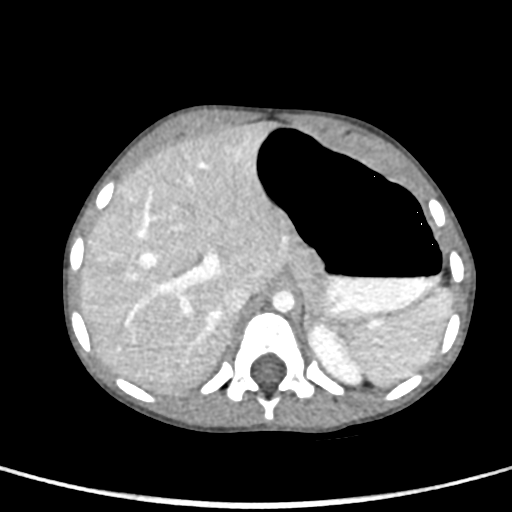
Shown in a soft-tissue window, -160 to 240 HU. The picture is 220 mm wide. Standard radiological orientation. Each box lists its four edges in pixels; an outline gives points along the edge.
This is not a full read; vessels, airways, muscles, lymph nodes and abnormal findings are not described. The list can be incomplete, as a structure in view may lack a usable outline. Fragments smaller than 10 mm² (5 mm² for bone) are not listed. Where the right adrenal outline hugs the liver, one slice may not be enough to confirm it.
Axial CT image, 3 y, female, contrast given.
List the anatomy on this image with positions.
[{"structure": "spinal canal", "location": ["outline (268, 353) (272, 353) (279, 356) (283, 360) (286, 369) (285, 375) (281, 381) (272, 386) (265, 386) (256, 382) (252, 376) (251, 371) (253, 362) (259, 356)"]},
{"structure": "liver", "location": ["outline (264, 120) (277, 123) (266, 128) (257, 139) (251, 155) (251, 170) (259, 194) (291, 232) (285, 267) (270, 284) (254, 293) (243, 305) (218, 363) (198, 388) (190, 391) (163, 389) (119, 375) (94, 351) (82, 313) (82, 260) (90, 230) (108, 207) (122, 177) (144, 158) (189, 138)"]},
{"structure": "spleen", "location": ["outline (442, 288) (451, 293) (452, 308) (431, 358) (418, 371) (397, 383) (383, 388) (374, 385) (349, 351) (347, 338) (398, 316)"]},
{"structure": "stomach", "location": ["outline (281, 124) (312, 132) (327, 143) (355, 154) (398, 178) (416, 192) (437, 230) (446, 255) (442, 279) (430, 293) (399, 311) (373, 317) (357, 325) (337, 327) (322, 319) (314, 264) (287, 220) (265, 199) (254, 172) (254, 154) (259, 141) (271, 127)"]},
{"structure": "pancreas", "location": ["outline (290, 242) (294, 243) (301, 248) (305, 252) (309, 261) (311, 269) (311, 289) (309, 293) (303, 291) (292, 271) (289, 253)"]},
{"structure": "left adrenal gland", "location": ["left=304, top=302, right=309, bottom=330"]},
{"structure": "left kidney", "location": ["outline (318, 324) (326, 326) (339, 337) (362, 374) (360, 383) (356, 385) (342, 383) (329, 375) (320, 365) (307, 339) (307, 334) (310, 328)"]},
{"structure": "skeleton", "location": ["left=70, top=241, right=83, bottom=267", "left=72, top=315, right=89, bottom=348", "left=97, top=185, right=112, bottom=206", "left=119, top=380, right=149, bottom=400", "outline (260, 314) (274, 314) (282, 318) (291, 329) (303, 362) (306, 365) (315, 364) (338, 385) (340, 391) (332, 393) (316, 385) (308, 396) (303, 397) (283, 389) (281, 383) (287, 372) (286, 365) (277, 354) (266, 352) (258, 356) (250, 367) (255, 387) (245, 391) (238, 399) (230, 397) (229, 385) (226, 382) (215, 390) (206, 392) (205, 385) (221, 367) (236, 359) (247, 325)", "left=263, top=400, right=275, bottom=416", "left=389, top=376, right=419, bottom=398", "left=430, top=202, right=444, bottom=223", "left=443, top=317, right=459, bottom=349", "left=450, top=255, right=463, bottom=279"]},
{"structure": "outer skin contour", "location": ["outline (204, 104) (319, 110) (356, 118) (396, 140) (441, 191) (471, 252) (475, 268) (475, 297) (467, 333) (455, 360) (422, 397) (380, 419) (327, 433) (206, 433) (175, 427) (131, 409) (101, 387) (82, 364) (68, 334) (62, 301) (64, 252) (74, 221) (104, 171) (143, 130) (173, 112)"]}]